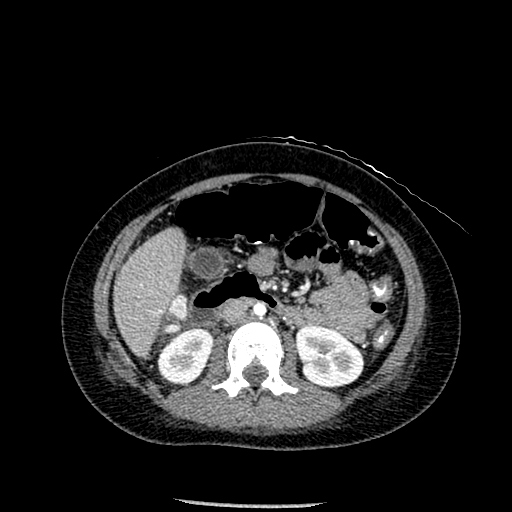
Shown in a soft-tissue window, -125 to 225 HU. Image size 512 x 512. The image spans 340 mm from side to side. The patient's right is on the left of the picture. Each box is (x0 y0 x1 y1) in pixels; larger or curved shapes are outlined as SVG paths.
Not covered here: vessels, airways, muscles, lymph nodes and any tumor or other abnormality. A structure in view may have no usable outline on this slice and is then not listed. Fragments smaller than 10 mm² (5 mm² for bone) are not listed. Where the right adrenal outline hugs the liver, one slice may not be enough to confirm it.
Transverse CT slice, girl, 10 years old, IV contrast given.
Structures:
Spinal canal at (243 364 268 382). Liver at outline M166 228H176L183 234L184 256L177 289L165 308L147 356L141 358L129 346L118 326L113 307L114 289L118 273L128 258Z; about 26.0 cm² on this slice. The gallbladder is at (189 247 223 277); about 3.7 cm² on this slice. Duodenum at outline M238 270H248L254 273L258 279L259 286L275 297L281 304L292 306L295 309V314L292 317L280 315L262 302L254 299H232L227 301L221 308L216 323L201 326L192 325L189 320L188 305L193 294Z; about 12.2 cm² on this slice. Small intestine at outline M314 228L321 230L338 253L342 270L359 275L369 295L388 306L385 315L360 344L326 325L294 323L297 311L308 304L309 295L327 283L319 268L301 273L286 266L282 256L268 275L259 276L246 265L248 257L259 248L275 247L282 253L287 241Z; about 29.5 cm² on this slice. Large intestine at (165 295 186 334); outline M286 180L318 186L354 203L380 232L385 242L383 247L372 255L342 249L327 237L318 224L283 240L249 244L242 239L197 237L174 220L177 203L191 194L245 181Z; (368 275 392 301); (372 320 394 351); about 52.4 cm² on this slice. Right kidney: (158 328 212 383); about 9.8 cm² on this slice. Left kidney: outline M307 326H320L333 330L354 346L362 359V368L356 378L343 385L322 386L310 381L305 376L298 353L296 334L300 329Z; about 13.7 cm² on this slice. Skeleton at outline M251 322L265 324L275 332L282 350L279 376L289 386L296 388V392L275 394L264 387L262 383L269 375L268 370L255 354L241 372L242 377L248 384L235 395L231 396L222 387L216 389L212 387L229 377L230 368L227 356L231 338L239 328Z. The outer skin contour is at outline M247 140H286L308 144L365 167L406 202L443 255L459 301V348L451 374L440 394L420 415L402 427L354 445L301 451L227 445H159L139 439L111 423L92 406L78 386L62 340V295L74 257L88 233L122 195L158 170L197 152Z.